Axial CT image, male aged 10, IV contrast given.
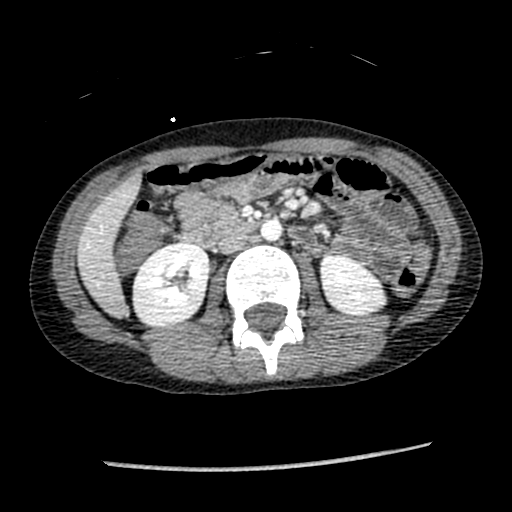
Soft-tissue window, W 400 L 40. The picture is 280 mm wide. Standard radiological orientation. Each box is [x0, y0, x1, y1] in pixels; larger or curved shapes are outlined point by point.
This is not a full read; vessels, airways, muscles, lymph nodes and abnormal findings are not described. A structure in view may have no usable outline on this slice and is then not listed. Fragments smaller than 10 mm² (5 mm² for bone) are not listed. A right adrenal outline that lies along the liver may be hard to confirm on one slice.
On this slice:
| Label | Position |
|---|---|
| Liver | outline 138,172 142,176 139,190 119,226 112,245 114,267 128,308 128,314 119,317 105,311 85,287 77,264 77,246 84,225 95,207 113,189; about 13.9 cm² on this slice |
| Large intestine | outline 253,151 263,152 268,157 259,169 230,180 176,191 171,198 169,227 163,243 146,255 130,274 122,275 115,256 116,242 144,190 145,170 163,163 211,160; [392, 235, 430, 296]; about 22.7 cm² on this slice |
| Right kidney | outline 176,243 194,244 207,255 208,279 203,299 198,309 181,322 165,326 147,324 137,316 133,305 132,289 136,274 152,253; about 15.3 cm² on this slice |
| Small intestine | outline 279,154 301,154 324,161 334,161 343,156 355,157 371,161 387,173 393,189 409,202 417,219 406,252 387,282 356,258 326,252 316,256 296,238 295,230 304,228 328,245 343,221 337,211 300,184 290,184 239,208 239,217 253,225 248,236 236,231 226,232 216,239 213,247 209,247 196,239 180,239 172,234 174,199 180,191 253,174; about 44.7 cm² on this slice |
| Left kidney | outline 326,254 348,257 365,267 378,280 385,292 386,301 383,307 366,315 351,315 336,310 328,302 321,282 320,263; about 9.1 cm² on this slice |
| Skeleton | outline 262,245 283,251 293,262 299,281 294,310 301,323 302,338 281,345 277,351 276,369 272,374 267,372 264,357 257,348 248,346 243,349 234,343 232,329 236,312 227,291 227,274 233,261 244,251 with a hole 261,301 280,303 289,309 283,328 276,333 269,346 255,331 247,328 247,322 241,315 244,310 |
| Outer skin contour | outline 264,117 318,119 380,135 420,154 442,174 465,205 477,231 482,254 482,275 477,295 457,327 413,361 364,381 332,387 232,395 169,393 122,383 96,375 58,352 46,339 34,317 29,279 38,238 65,192 99,162 164,132 218,120 |